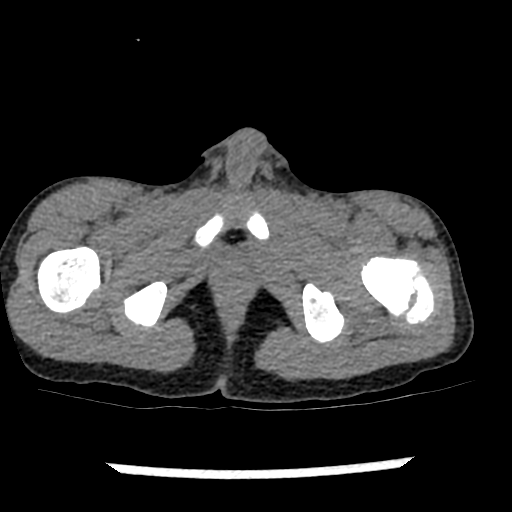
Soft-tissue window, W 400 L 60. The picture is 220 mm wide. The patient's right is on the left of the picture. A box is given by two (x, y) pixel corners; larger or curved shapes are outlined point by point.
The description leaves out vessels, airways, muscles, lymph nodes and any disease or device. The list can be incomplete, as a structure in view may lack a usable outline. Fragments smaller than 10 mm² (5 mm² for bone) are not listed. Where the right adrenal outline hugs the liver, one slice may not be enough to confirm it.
Axial CT image, 6-year-old boy.
On this slice:
| Organ or tissue | Where |
|---|---|
| Right proximal femur | outline (78, 247) (89, 247) (97, 253) (100, 286) (89, 295) (80, 307) (68, 312) (55, 312) (45, 304) (38, 290) (38, 268) (51, 252) |
| Prostate | (214, 246)-(243, 266) |
| Rectum | (218, 284)-(247, 303) |
| Left proximal femur | outline (374, 256) (409, 258) (417, 263) (434, 300) (433, 310) (424, 321) (409, 323) (405, 311) (398, 316) (394, 315) (368, 292) (360, 273) (364, 264) |
| Other bones | (124, 281)-(166, 326); (196, 215)-(222, 246); (247, 213)-(268, 239); (302, 283)-(343, 342) |
| Outer skin contour | outline (240, 130) (262, 134) (303, 180) (317, 188) (337, 192) (389, 190) (411, 196) (428, 206) (447, 229) (459, 260) (473, 320) (465, 350) (450, 363) (394, 389) (307, 403) (250, 403) (216, 396) (164, 399) (112, 385) (58, 383) (37, 375) (26, 364) (1, 306) (4, 302) (0, 272) (1, 236) (24, 207) (49, 186) (80, 176) (111, 176) (151, 184) (172, 182) (188, 173) (215, 144) |